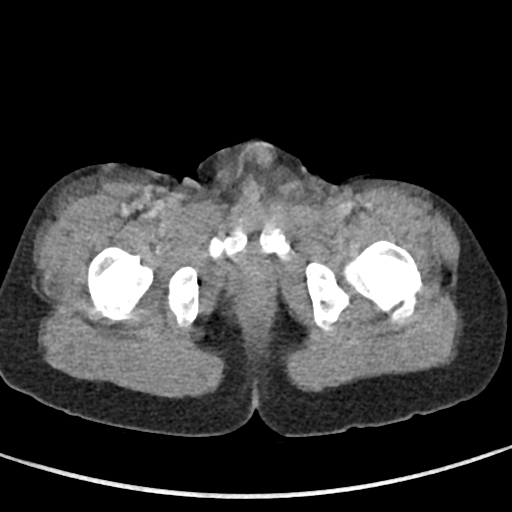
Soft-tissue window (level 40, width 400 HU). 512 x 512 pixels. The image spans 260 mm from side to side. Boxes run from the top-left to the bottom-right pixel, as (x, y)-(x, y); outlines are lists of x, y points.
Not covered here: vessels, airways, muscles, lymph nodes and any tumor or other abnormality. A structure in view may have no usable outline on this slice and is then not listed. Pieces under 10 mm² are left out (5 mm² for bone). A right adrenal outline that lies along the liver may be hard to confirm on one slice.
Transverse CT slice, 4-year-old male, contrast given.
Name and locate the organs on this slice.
Right proximal femur at outline (109, 247) (117, 247) (131, 255) (141, 256) (144, 264) (153, 272) (153, 280) (149, 287) (131, 310) (118, 320) (110, 320) (100, 314) (92, 301) (88, 284) (88, 273) (92, 261) (100, 252). Rectum: outline (250, 293) (266, 293) (271, 294) (276, 298) (277, 307) (275, 317) (273, 321) (265, 327) (239, 327) (233, 324) (228, 317) (228, 307) (230, 303) (235, 298). Prostate at outline (251, 256) (265, 258) (269, 260) (273, 266) (273, 276) (271, 280) (263, 286) (258, 287) (250, 285) (242, 276) (242, 264) (245, 259). The left proximal femur is at outline (378, 240) (390, 241) (404, 249) (415, 261) (421, 276) (420, 290) (413, 312) (398, 323) (389, 319) (373, 300) (358, 292) (344, 275) (348, 264). Other bones at outline (185, 267) (190, 267) (195, 272) (197, 283) (197, 312) (193, 319) (189, 321) (179, 321) (170, 306) (170, 281) (178, 270); outline (238, 231) (241, 232) (245, 237) (245, 244) (240, 250) (231, 254) (223, 251) (217, 256) (211, 254) (210, 245) (214, 239) (223, 241) (228, 238) (231, 238); outline (272, 230) (279, 231) (288, 246) (288, 250) (283, 256) (273, 251) (266, 251) (262, 247) (260, 241) (261, 237) (263, 235) (268, 234); outline (313, 263) (320, 264) (330, 270) (336, 284) (347, 296) (347, 303) (336, 319) (324, 326) (318, 324) (314, 318) (314, 307) (308, 288) (306, 270) (308, 266). The outer skin contour is at outline (250, 135) (262, 136) (287, 149) (306, 166) (328, 178) (388, 173) (419, 180) (449, 197) (468, 214) (510, 298) (510, 340) (494, 377) (485, 389) (471, 399) (441, 411) (388, 426) (355, 429) (325, 437) (275, 434) (262, 422) (256, 410) (241, 428) (227, 435) (173, 437) (87, 421) (53, 409) (2, 384) (1, 272) (30, 213) (45, 191) (73, 170) (102, 162) (130, 162) (166, 172) (186, 172) (216, 151) (243, 142).